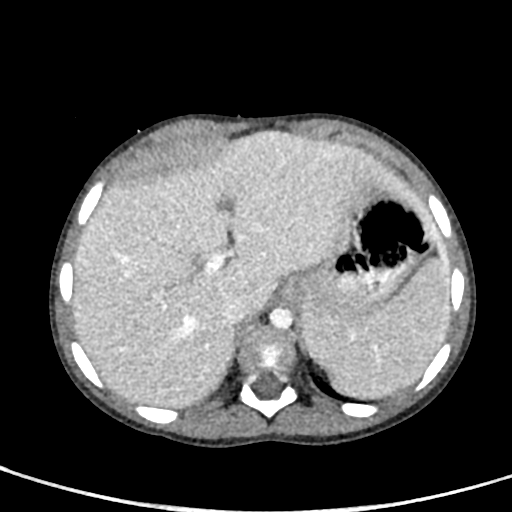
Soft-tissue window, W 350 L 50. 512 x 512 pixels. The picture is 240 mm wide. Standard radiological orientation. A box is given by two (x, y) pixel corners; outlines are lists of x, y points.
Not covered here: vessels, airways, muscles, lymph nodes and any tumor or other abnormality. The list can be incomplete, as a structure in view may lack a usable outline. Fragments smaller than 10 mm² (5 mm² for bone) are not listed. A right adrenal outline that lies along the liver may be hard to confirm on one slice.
Pediatric CT, axial slice, 3 y, girl, with contrast.
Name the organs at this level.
Liver, gallbladder, spinal canal, stomach and spleen.
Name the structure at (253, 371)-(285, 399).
Spinal canal.
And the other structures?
Liver: outline (265, 130) (349, 146) (384, 163) (411, 187) (429, 212) (445, 244) (449, 263) (440, 257) (429, 225) (416, 209) (390, 194) (371, 197) (352, 212) (349, 238) (343, 249) (321, 263) (287, 274) (258, 312) (250, 315) (235, 299) (221, 306) (220, 314) (234, 333) (234, 346) (225, 378) (211, 396) (190, 407) (170, 408) (138, 403) (118, 395) (94, 367) (75, 321) (76, 257) (92, 214) (105, 194) (117, 185) (171, 170) (196, 170) (233, 141) with a hole (221, 195) (234, 201) (232, 210) (220, 211) (217, 208) with a hole (194, 256) (204, 260) (201, 272) (191, 264)
Gallbladder: (192, 257)-(203, 269)
Stomach: outline (382, 196) (393, 197) (423, 218) (437, 256) (427, 258) (384, 306) (367, 315) (349, 317) (339, 314) (308, 293) (303, 297) (299, 312) (284, 304) (278, 294) (282, 281) (295, 271) (318, 266) (339, 254) (349, 243) (351, 219) (356, 209)
Spleen: outline (433, 258) (442, 261) (445, 271) (444, 317) (438, 346) (421, 377) (406, 389) (378, 398) (356, 397) (336, 391) (327, 370) (313, 358) (304, 340) (302, 312) (306, 297) (345, 318) (369, 316) (389, 304) (422, 265)
Bones: (59, 263)-(72, 301); outline (74, 342) (79, 345) (83, 350) (86, 357) (92, 365) (101, 383) (101, 386) (95, 384) (90, 380) (84, 374) (76, 362) (72, 352) (72, 344); outline (99, 183) (101, 184) (101, 193) (97, 203) (85, 222) (80, 223) (78, 216) (84, 199) (90, 190); (137, 406)-(176, 423); outline (245, 384) (260, 401) (278, 400) (282, 392) (288, 387) (294, 391) (295, 399) (279, 408) (270, 416) (267, 416) (259, 409) (248, 405) (242, 400) (241, 392); (263, 346)-(278, 365); (342, 403)-(375, 416); outline (445, 345) (449, 346) (449, 353) (444, 364) (423, 387) (417, 389) (416, 388) (422, 381) (428, 366) (437, 353); outline (430, 196) (433, 196) (445, 210) (450, 226) (450, 234) (448, 236) (446, 236) (442, 232) (432, 213) (429, 206); (451, 269)-(464, 309)
Skin surface: outline (300, 112) (339, 114) (382, 130) (410, 150) (443, 191) (465, 237) (475, 277) (475, 323) (459, 366) (441, 391) (422, 409) (380, 433) (341, 445) (308, 447) (269, 441) (229, 449) (202, 449) (121, 423) (99, 409) (74, 384) (62, 364) (50, 327) (48, 290) (52, 262) (66, 217) (78, 193) (94, 169) (119, 144) (155, 122) (182, 114) (269, 117)